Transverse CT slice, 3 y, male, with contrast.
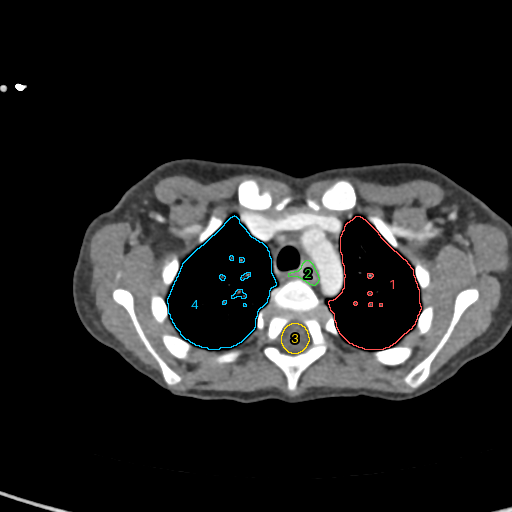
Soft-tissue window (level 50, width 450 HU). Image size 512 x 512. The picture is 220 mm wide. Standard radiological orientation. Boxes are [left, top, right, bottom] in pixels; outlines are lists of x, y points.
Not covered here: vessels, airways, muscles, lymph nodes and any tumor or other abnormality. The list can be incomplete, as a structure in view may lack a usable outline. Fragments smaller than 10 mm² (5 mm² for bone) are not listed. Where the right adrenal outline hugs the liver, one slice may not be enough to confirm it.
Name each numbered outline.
1: left lung
2: esophagus
3: spinal canal
4: right lung
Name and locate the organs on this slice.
- Right lung: outline 234,215 252,237 267,247 276,285 270,289 267,302 258,310 254,329 241,342 231,347 208,349 195,345 180,334 168,313 167,298 182,263
- Spinal canal: [281, 323, 309, 353]
- Esophagus: [288, 260, 319, 285]
- Left lung: outline 355,216 365,219 407,261 419,289 421,309 415,324 395,343 383,349 364,349 349,343 339,333 328,304 344,287 340,236 345,224
- Skeleton: outline 117,289 122,289 130,293 133,299 133,311 135,318 143,335 157,356 180,378 178,381 174,383 168,383 166,381 159,362 147,348 140,337 130,314 121,304 114,299 113,293; [152, 296, 166, 322]; [163, 259, 177, 283]; [163, 335, 188, 357]; [200, 218, 221, 240]; [218, 353, 235, 361]; [238, 181, 271, 209]; [258, 318, 261, 325]; outline 307,320 315,320 318,323 325,351 300,372 295,383 295,387 293,389 290,389 288,386 288,377 285,372 266,355 265,350 267,348 275,348 280,354 292,357 307,352 315,345 308,326 305,322; [268, 317, 287, 338]; [273, 280, 318, 310]; [322, 182, 355, 210]; [326, 320, 335, 333]; [372, 218, 396, 245]; [376, 347, 410, 364]; outline 469,289 475,289 477,291 477,299 471,303 460,315 447,339 430,362 429,372 426,378 415,386 411,385 405,379 438,346 451,324 454,315 456,298 461,292; [416, 265, 429, 287]; [418, 307, 432, 333]
- Outer skin contour: outline 184,159 252,164 293,174 385,163 413,163 440,172 510,220 510,335 442,383 406,399 334,397 309,401 240,402 187,397 165,389 87,329 75,305 73,278 82,241 93,221 148,173 166,163